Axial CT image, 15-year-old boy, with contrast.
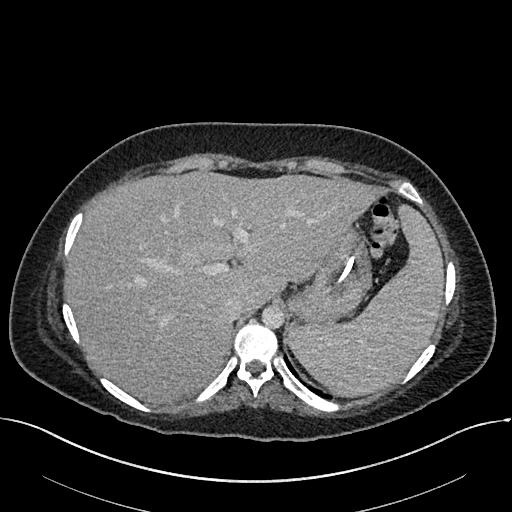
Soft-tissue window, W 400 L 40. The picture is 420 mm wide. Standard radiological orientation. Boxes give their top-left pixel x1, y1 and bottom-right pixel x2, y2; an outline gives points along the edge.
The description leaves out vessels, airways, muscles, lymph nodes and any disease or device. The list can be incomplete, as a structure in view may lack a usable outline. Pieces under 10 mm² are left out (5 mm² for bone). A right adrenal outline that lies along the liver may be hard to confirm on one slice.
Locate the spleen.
Outline [402, 204, 414, 208, 426, 220, 443, 259, 443, 294, 429, 341, 404, 377, 390, 387, 361, 396, 333, 395, 291, 351, 288, 333, 301, 325, 351, 322, 406, 264, 410, 247, 400, 223, 398, 208].
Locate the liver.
Outline [189, 172, 258, 181, 281, 176, 305, 176, 388, 189, 350, 223, 312, 275, 300, 281, 288, 281, 247, 317, 242, 316, 242, 307, 236, 297, 228, 297, 223, 302, 224, 318, 233, 326, 231, 346, 222, 368, 207, 385, 182, 399, 147, 401, 98, 374, 90, 365, 66, 293, 66, 272, 84, 213, 95, 201, 129, 182].
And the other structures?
Spinal canal: x1=245 y1=359 x2=262 y2=372
Stomach: outline [350, 226, 365, 244, 372, 274, 371, 287, 355, 310, 341, 321, 294, 322, 288, 310, 288, 298, 299, 294, 312, 283, 321, 265]
Large intestine: x1=369 y1=197 x2=399 y2=259
Bones: outline [65, 304, 69, 307, 75, 322, 75, 326, 78, 333, 77, 341, 73, 338, 64, 319, 63, 307]; outline [79, 214, 81, 214, 81, 223, 71, 246, 66, 253, 65, 244, 68, 229, 72, 220]; outline [102, 379, 105, 379, 112, 383, 148, 410, 144, 411, 138, 409, 116, 397, 104, 386, 101, 381]; outline [233, 358, 235, 358, 237, 361, 228, 373, 225, 383, 209, 397, 203, 400, 199, 400, 198, 398, 201, 393, 223, 371]; outline [248, 325, 258, 325, 267, 328, 272, 332, 276, 339, 276, 348, 269, 360, 273, 374, 259, 387, 255, 396, 250, 385, 245, 380, 241, 379, 237, 373, 242, 360, 235, 347, 235, 340, 238, 332] with a hole [254, 358, 257, 358, 266, 364, 266, 370, 261, 374, 261, 379, 250, 379, 250, 374, 245, 370, 245, 363]; outline [276, 358, 280, 358, 291, 374, 309, 391, 327, 402, 335, 404, 337, 408, 331, 411, 319, 409, 308, 404, 294, 393, 285, 385, 284, 379, 274, 363, 274, 360]; outline [405, 183, 409, 184, 413, 188, 421, 202, 408, 197, 400, 191, 400, 188]; outline [430, 345, 432, 345, 434, 349, 429, 359, 418, 371, 405, 381, 412, 366]; x1=445 y1=263 x2=455 y2=302
Skin surface: outline [184, 122, 345, 126, 382, 136, 422, 160, 439, 177, 461, 209, 487, 265, 495, 300, 495, 337, 483, 366, 446, 395, 414, 413, 364, 431, 313, 441, 258, 441, 183, 433, 165, 435, 103, 415, 29, 375, 12, 351, 8, 319, 12, 289, 22, 257, 44, 215, 68, 183, 115, 144, 144, 130]